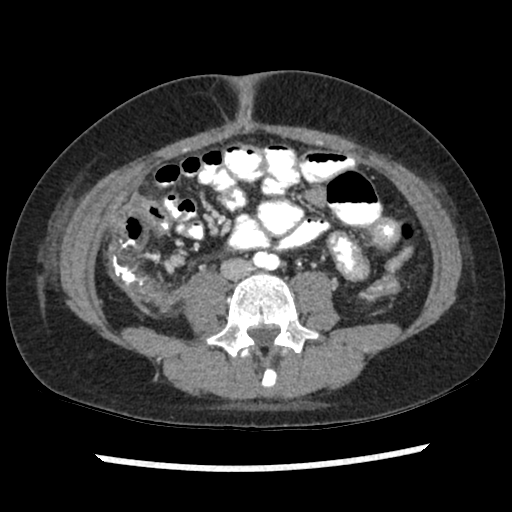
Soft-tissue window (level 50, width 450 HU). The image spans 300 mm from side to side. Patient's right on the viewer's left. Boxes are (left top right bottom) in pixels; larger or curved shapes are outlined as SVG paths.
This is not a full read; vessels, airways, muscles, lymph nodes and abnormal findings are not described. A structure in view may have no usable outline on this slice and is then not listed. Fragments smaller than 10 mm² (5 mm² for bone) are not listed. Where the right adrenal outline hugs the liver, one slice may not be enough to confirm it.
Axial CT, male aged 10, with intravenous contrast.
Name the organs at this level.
Small intestine and large intestine.
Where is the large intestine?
Outline M125 210L137 213L148 228L147 241L138 256L139 264L146 272L169 288L168 296L156 307L145 303L129 291L113 275L107 264L106 252L111 221L116 214Z; outline M308 215L317 216L327 220L330 222L332 226L331 228L320 237L303 247L284 253H278L274 251V243L280 238L289 234Z; outline M403 217H410L415 221L418 242L412 256L395 273L401 285V291L370 304L365 303L358 298L357 294L360 290L383 274L384 263L399 250L402 244V233L399 220Z; 21.8 cm².
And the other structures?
- Small intestine: (141 190 205 241); outline M233 141L257 146L288 144L299 156L307 149L351 155L374 185L383 215L398 222L400 242L390 252L378 253L355 229L335 217L327 206L318 209L307 202L300 192L308 184L301 182L287 191V197L305 212L291 230L274 239L266 249L226 255L222 246L235 216L256 209L263 196L259 188L262 179L238 182L249 202L231 213L216 199L218 193L213 188L197 182L196 175H182L166 187L155 186L151 175L162 163L178 162L183 156Z; (326 229 371 282); 64.4 cm²
- Bones: outline M259 274L276 277L287 286L293 299L298 323L317 334L315 338L307 337L299 352L274 343L281 328L277 324H267L262 320L246 330L253 344L247 347L248 354L245 357H240L238 352L233 356L221 345L208 343V338L226 327L236 287L244 280Z; (262 369 275 386)
- Skin surface: outline M273 70L326 74L377 94L422 125L464 171L491 222L505 282V305L499 332L484 363L450 392L413 409L362 423L298 429H198L155 425L84 407L50 390L24 361L12 332L6 305L10 244L24 205L40 178L86 129L117 106L150 88L187 76Z